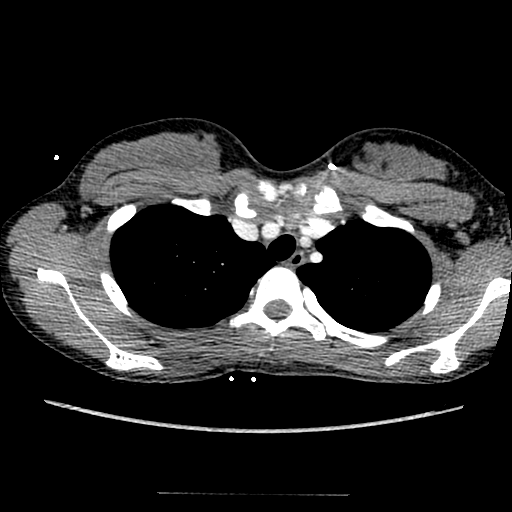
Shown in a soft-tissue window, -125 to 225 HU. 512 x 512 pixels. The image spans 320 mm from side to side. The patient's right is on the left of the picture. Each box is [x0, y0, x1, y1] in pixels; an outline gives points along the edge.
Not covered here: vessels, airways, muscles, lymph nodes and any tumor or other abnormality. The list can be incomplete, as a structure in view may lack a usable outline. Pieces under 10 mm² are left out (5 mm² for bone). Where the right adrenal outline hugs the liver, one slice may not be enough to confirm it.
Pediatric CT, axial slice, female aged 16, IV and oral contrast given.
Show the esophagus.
At [288, 250, 304, 266].
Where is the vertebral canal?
Outline 273,300 283,300 289,305 290,311 285,317 281,319 272,319 266,315 264,308 269,302.
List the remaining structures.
- Right breast: outline 173,118 199,119 223,128 241,145 242,164 231,171 205,176 156,168 130,169 107,177 90,199 83,200 74,195 70,188 72,175 93,146 122,130
- Right lung: outline 155,206 176,206 198,216 222,216 239,239 256,242 265,249 271,265 249,288 238,309 208,325 171,327 151,321 130,304 112,266 112,241 114,235 137,214
- Left lung: outline 349,222 400,230 420,244 429,260 429,284 420,305 386,329 365,331 337,321 297,273 307,264 319,264 324,255 317,247 318,242
- Left breast: outline 376,128 402,129 442,143 473,168 481,188 476,193 469,193 436,182 383,179 346,169 331,159 331,149 337,142 356,132
- Bone: outline 38,268 58,271 65,278 71,296 80,311 110,343 118,349 128,353 152,357 158,362 161,368 153,369 146,366 138,366 129,369 119,369 108,365 106,362 110,357 110,351 107,345 78,315 69,294 62,285 57,282 47,282 38,279; outline 103,273 107,274 120,289 126,302 125,307 129,314 126,314 119,310 106,293 101,281 101,274; outline 127,205 132,205 135,208 134,214 113,230 109,230 107,227 107,223 112,214 120,208; outline 175,199 204,199 209,203 209,213 206,215 197,213 183,205 173,202 173,200; outline 280,267 287,269 301,292 304,289 311,291 321,308 337,323 357,332 382,337 385,341 378,345 364,347 327,332 323,339 317,340 309,330 299,325 290,325 275,335 254,322 233,325 231,321 240,314 246,313 254,303 260,280 273,268 with a hole 277,298 288,302 292,311 285,319 276,323 268,318 262,309 270,300 with a hole 304,302 321,323 304,309 302,305; outline 242,193 245,194 247,197 247,207 254,213 250,217 242,216 237,213 237,206 235,200 238,195; [259, 182, 275, 199]; [299, 185, 305, 194]; outline 326,189 332,190 334,192 340,209 324,213 317,213 315,211 315,206 317,203 316,196 318,196 321,192 323,192; outline 370,205 395,218 406,221 411,225 413,230 410,231 398,226 376,225 366,220 364,218 364,214 366,212 367,206; outline 497,277 509,281 509,290 507,293 491,300 483,313 459,337 454,348 458,362 457,367 445,372 433,372 430,367 440,356 440,351 436,348 425,348 423,350 412,351 396,362 390,365 386,364 386,359 396,352 424,346 444,338 460,328 474,314 482,300 488,284; outline 433,285 439,286 440,292 438,300 430,311 424,313 423,311 426,305 426,296
- Body surface (skin): outline 175,117 213,122 234,135 260,162 281,170 315,159 350,134 379,127 424,134 462,156 499,191 510,213 510,299 497,339 484,365 458,381 439,386 263,373 235,373 186,385 137,385 93,373 36,338 15,317 1,296 1,225 27,203 58,185 86,152 108,135 136,124